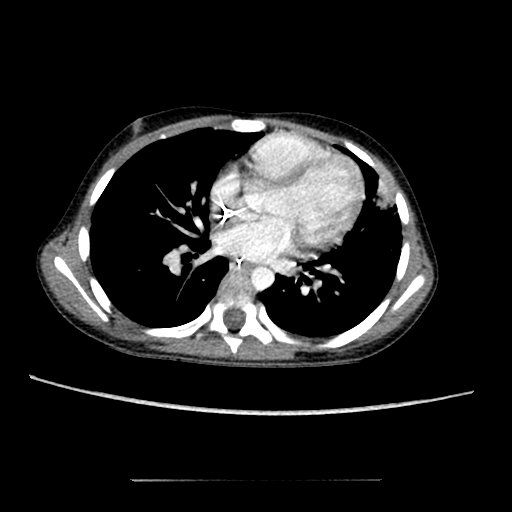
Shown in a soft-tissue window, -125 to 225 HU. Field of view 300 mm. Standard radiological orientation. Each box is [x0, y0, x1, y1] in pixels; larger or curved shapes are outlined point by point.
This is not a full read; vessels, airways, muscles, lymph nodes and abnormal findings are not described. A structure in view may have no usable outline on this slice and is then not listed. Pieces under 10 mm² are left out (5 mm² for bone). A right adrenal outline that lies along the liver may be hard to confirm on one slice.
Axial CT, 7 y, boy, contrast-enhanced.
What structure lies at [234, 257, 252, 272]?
Esophagus.
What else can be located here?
- Spinal canal: outline 229,309 239,309 245,312 244,321 240,328 230,329 225,324 223,318 224,313 226,310
- Right lung: outline 200,128 258,133 260,137 242,152 235,153 217,171 207,195 201,198 201,205 207,205 206,225 193,212 191,198 182,206 169,203 183,216 189,214 197,231 171,224 190,238 206,236 209,245 199,252 187,243 180,243 163,255 161,263 179,277 185,265 182,261 184,255 191,256 188,262 191,273 220,256 227,261 227,270 215,293 196,317 170,327 145,325 117,307 94,273 90,256 92,214 112,177 136,153 159,140 with a hole 194,180 197,186 192,196 189,184 with a hole 156,208 171,221 152,216 149,213
- Left lung: outline 360,162 377,176 372,201 382,210 393,209 399,219 401,246 391,285 363,319 344,331 331,335 307,335 284,329 270,318 260,296 274,283 277,275 298,283 302,296 310,292 316,295 323,284 323,276 330,274 344,282 341,272 321,258 343,244 362,210 366,200 366,180
- Heart: outline 275,133 306,136 343,153 358,167 364,190 359,211 340,241 315,257 283,271 238,253 219,250 211,237 211,193 216,180 228,165 258,141
- Bones: outline 56,257 59,257 63,260 85,294 105,315 107,319 106,320 104,320 88,303 74,283 56,267 54,263; [78, 228, 89, 259]; outline 112,169 113,172 103,190 96,200 93,203 91,203 91,195 97,183 106,172; [91, 279, 109, 311]; outline 207,306 209,306 210,309 209,319 188,335 181,337 173,337 157,336 148,333 149,330 153,329 174,328 187,324 199,317; outline 219,303 225,306 222,312 222,321 227,330 225,333 222,333 210,327 214,318 213,309; [224, 336, 241, 352]; outline 235,120 260,121 263,124 263,127 253,131 241,131 233,127 232,124; outline 245,303 250,303 255,307 255,318 257,322 264,330 268,332 269,329 259,317 260,308 263,307 267,317 271,322 287,338 291,340 292,343 277,339 271,332 269,333 271,336 271,340 267,343 264,343 256,336 250,333 244,336 241,335 240,330 246,321 246,312 243,309 243,305; outline 386,300 388,300 388,303 383,313 366,331 356,338 342,345 336,347 326,345 340,335 358,325; outline 347,143 355,146 364,152 371,159 373,165 369,164 354,153 346,145; outline 418,276 421,276 423,278 422,284 397,308 394,309 394,305 396,302 402,296 413,280; [395, 193, 408, 223]; [397, 244, 409, 279]
- Skin surface: outline 184,106 327,116 363,131 392,156 413,191 437,262 437,283 433,295 417,320 400,338 375,355 354,363 315,367 230,367 123,353 87,336 58,312 38,276 36,260 41,244 61,218 95,158 121,130 148,114